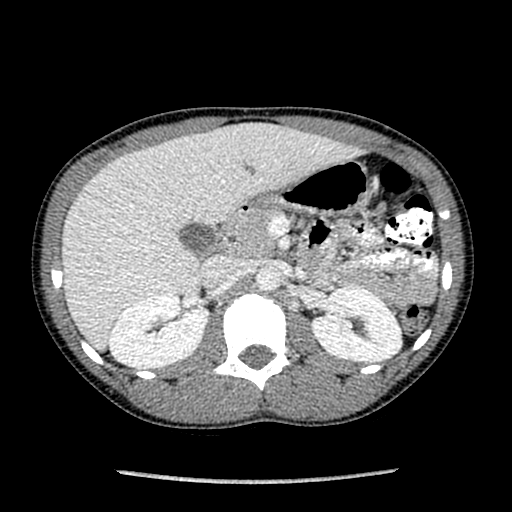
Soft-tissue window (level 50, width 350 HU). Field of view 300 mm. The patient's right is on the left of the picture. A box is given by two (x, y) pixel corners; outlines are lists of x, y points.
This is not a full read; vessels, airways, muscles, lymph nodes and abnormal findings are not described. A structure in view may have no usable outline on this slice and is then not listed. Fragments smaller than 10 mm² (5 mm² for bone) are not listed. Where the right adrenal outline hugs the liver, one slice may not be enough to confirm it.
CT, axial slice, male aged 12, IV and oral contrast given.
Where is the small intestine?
Outline (319, 217) (362, 218) (375, 225) (390, 246) (433, 251) (439, 260) (433, 301) (426, 304) (411, 300) (393, 308) (361, 285) (345, 284) (323, 290) (308, 283) (305, 273) (295, 262) (295, 250) (303, 227).
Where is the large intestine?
Outline (385, 160) (392, 161) (406, 170) (427, 193) (432, 204) (436, 226) (436, 241) (433, 246) (429, 248) (408, 247) (390, 243) (387, 240) (384, 230) (392, 206) (381, 192) (377, 182) (378, 166); (400, 304)-(428, 336).
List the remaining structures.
Spinal canal: (241, 345)-(271, 367)
Liver: outline (242, 123) (286, 126) (333, 138) (365, 151) (251, 198) (216, 223) (184, 222) (177, 230) (177, 240) (199, 260) (199, 286) (186, 294) (159, 291) (127, 304) (109, 328) (105, 349) (95, 349) (74, 323) (65, 298) (61, 240) (64, 220) (73, 200) (97, 173) (124, 154) (173, 138)
Gallbladder: (179, 223)-(215, 252)
Stomach: outline (346, 160) (358, 160) (367, 170) (371, 182) (371, 198) (368, 208) (363, 211) (344, 215) (324, 214) (282, 206) (258, 205) (255, 202) (258, 196) (285, 188) (314, 172)
Pancreas: (240, 207)-(275, 260)
Duodenum: outline (249, 200) (251, 200) (254, 203) (255, 208) (242, 221) (239, 226) (238, 232) (235, 235) (231, 236) (227, 234) (224, 230) (224, 223) (241, 205)
Right kidney: outline (164, 293) (173, 293) (180, 298) (196, 295) (208, 309) (207, 324) (197, 349) (181, 361) (154, 369) (140, 369) (120, 363) (112, 356) (108, 346) (110, 333) (119, 315) (129, 306)
Left kidney: outline (345, 286) (360, 286) (369, 291) (396, 318) (402, 334) (402, 344) (392, 357) (375, 363) (337, 359) (329, 355) (314, 336) (312, 320) (327, 311) (330, 294) (336, 288)
Bones: (52, 270)-(61, 286); (84, 345)-(101, 361); (138, 371)-(152, 378); outline (246, 294) (256, 294) (271, 301) (279, 307) (285, 319) (286, 363) (277, 373) (271, 375) (261, 388) (249, 379) (217, 371) (228, 356) (224, 337) (224, 314) (234, 301) with a hole (252, 343) (266, 345) (276, 353) (276, 356) (259, 370) (248, 367) (237, 356); (362, 365)-(378, 373); (414, 331)-(429, 348); (441, 211)-(448, 218); (442, 264)-(451, 288)
Skin surface: outline (203, 106) (307, 106) (366, 116) (422, 145) (454, 181) (467, 212) (473, 243) (473, 281) (469, 301) (455, 333) (437, 359) (414, 383) (378, 411) (355, 421) (325, 427) (278, 423) (255, 423) (217, 430) (161, 427) (129, 415) (108, 400) (70, 364) (50, 336) (34, 297) (31, 253) (38, 211) (52, 180) (81, 149) (125, 124) (161, 112)